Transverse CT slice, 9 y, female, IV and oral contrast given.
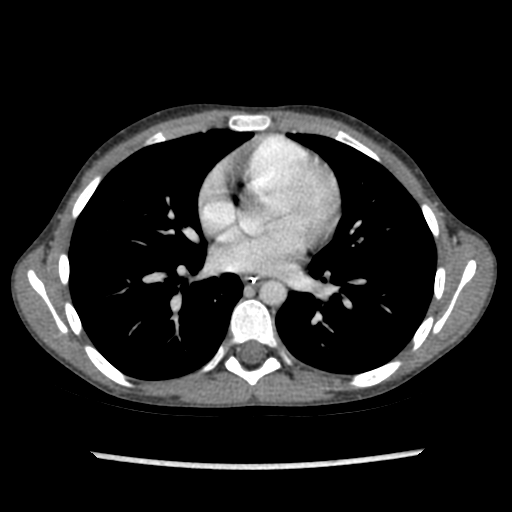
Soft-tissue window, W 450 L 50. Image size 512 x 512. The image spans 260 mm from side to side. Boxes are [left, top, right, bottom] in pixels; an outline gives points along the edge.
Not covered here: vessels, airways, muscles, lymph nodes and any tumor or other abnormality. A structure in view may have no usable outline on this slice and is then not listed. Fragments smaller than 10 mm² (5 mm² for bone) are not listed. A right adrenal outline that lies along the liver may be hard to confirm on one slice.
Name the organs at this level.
Right lung, heart, spinal canal, esophagus and left lung.
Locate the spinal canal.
At [239, 339, 264, 364].
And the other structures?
- Right lung: outline 213,129 246,132 250,136 210,169 197,193 197,216 206,243 201,268 192,274 179,264 175,272 188,283 226,273 235,274 243,285 241,296 231,311 227,330 217,350 197,369 168,379 140,379 127,375 94,345 72,301 68,253 74,226 102,180 129,156 146,146 with a hole 187,225 199,235 199,243 190,241 181,231 with a hole 154,271 164,271 168,276 162,282 145,284 141,278 with a hole 178,291 182,294 182,306 178,312 177,327 171,319 169,300
- Heart: outline 263,135 286,137 308,148 326,163 339,190 339,218 329,241 288,280 260,271 208,274 204,265 209,244 198,212 200,189 209,172 222,159 249,140
- Esophagus: [244, 273, 261, 285]
- Left lung: outline 297,133 327,136 385,167 417,202 435,242 437,259 433,294 425,316 399,353 382,365 360,373 331,373 303,363 289,352 276,329 276,313 290,291 308,292 327,299 340,288 317,280 308,272 312,256 331,239 338,224 341,197 331,168 315,152 291,137
- Skeleton: outline 30,270 33,271 37,278 43,284 47,298 55,313 67,329 65,332 62,332 60,330 48,305 31,285 28,278 28,272; [58, 255, 69, 283]; [65, 303, 80, 333]; outline 97,177 99,178 99,180 93,192 81,210 74,216 72,212 74,204 85,188; outline 87,346 93,348 100,354 123,376 124,380 129,385 118,383 100,371 88,356 85,349; [146, 133, 164, 144]; outline 221,347 223,349 223,353 220,358 211,368 205,370 204,368 215,358; outline 231,357 235,358 240,367 247,372 259,369 269,358 274,358 279,363 279,367 261,376 254,384 250,384 244,378 226,367 226,362; [230, 116, 269, 130]; [231, 300, 275, 345]; outline 340,131 354,138 359,143 368,148 377,156 378,159 368,155 352,145 337,139 336,136; outline 392,362 399,362 399,365 392,373 381,381 367,386 357,386 352,383 356,376; [414, 317, 432, 349]; [422, 205, 438, 235]; outline 470,260 473,260 475,262 475,271 471,278 464,284 459,291 453,304 453,307 443,325 435,333 433,328 448,309 461,281 464,270; [434, 268, 445, 298]
- Outer skin contour: outline 187,104 320,106 348,114 394,142 414,161 449,210 476,231 493,253 496,267 493,293 473,329 452,349 397,387 368,399 325,406 198,409 147,405 109,395 61,364 33,338 16,309 11,284 16,263 47,224 80,169 102,144 150,114